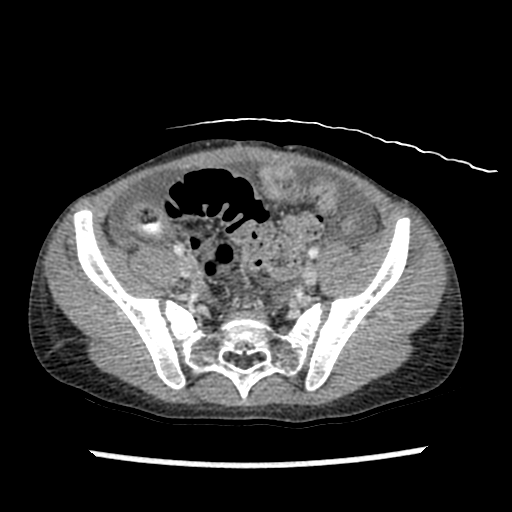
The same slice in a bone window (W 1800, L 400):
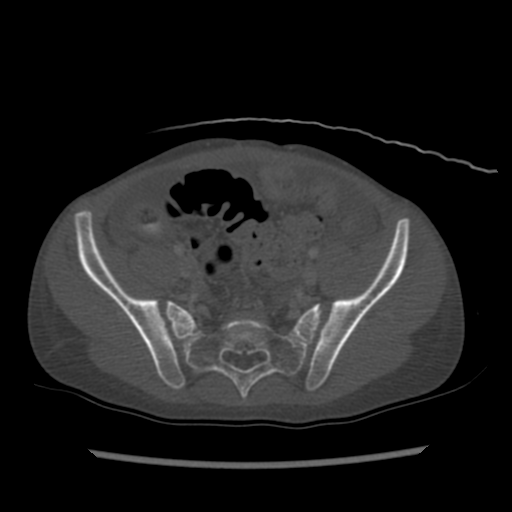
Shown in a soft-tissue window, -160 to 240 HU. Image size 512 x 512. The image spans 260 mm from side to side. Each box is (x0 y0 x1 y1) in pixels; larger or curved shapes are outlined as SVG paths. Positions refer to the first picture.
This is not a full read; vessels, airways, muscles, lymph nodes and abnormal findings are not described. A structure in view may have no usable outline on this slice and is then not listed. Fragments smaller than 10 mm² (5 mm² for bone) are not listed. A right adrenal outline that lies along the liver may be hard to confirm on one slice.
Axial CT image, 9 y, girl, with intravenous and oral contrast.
Structures:
- Large intestine: outline M137 202L151 204L160 211L166 226L164 232L159 238L151 241L142 239L130 231L125 225L123 220V215L125 211L131 205Z; outline M274 163L290 166L306 187L316 176L331 174L336 195L334 217L326 222L323 235L306 247L301 259V273L292 281L277 283L244 268L239 259L233 278L227 285L208 281L194 263L183 240L187 229L206 220L176 222L169 219L163 210L168 188L183 173L202 166L232 167L255 182L257 171Z; 42.7 cm²
- Bones: outline M82 210L91 212L92 229L98 249L124 291L135 298H152L158 301L160 315L172 339L179 370L183 376L184 384L181 387L173 388L158 375L152 357L136 328L122 309L89 278L81 266L77 252L74 215Z; outline M168 300L191 314L196 324L195 332L211 331L225 335L228 333L222 328L227 323L250 319L265 321L276 331L277 337L287 336L298 318L313 305L318 303L321 313L314 336L307 345L305 363L296 374L291 378L276 371L265 375L249 388L244 398L226 375L215 370H196L186 362L184 340L174 335L165 313Z with a hole M230 349L238 350L242 357L261 350L267 359L242 370L225 360L226 351Z; outline M401 218L409 220V239L406 261L398 280L364 315L340 350L324 381L314 389H308L306 381L309 364L332 302L359 295L368 287L389 251L396 223Z
- Skin surface: outline M207 138L260 140L321 150L406 199L427 217L452 260L463 310V339L459 356L440 385L409 399L340 418L307 422L176 419L104 401L60 381L43 367L30 339L28 306L36 260L56 219L77 198L133 167L174 147Z